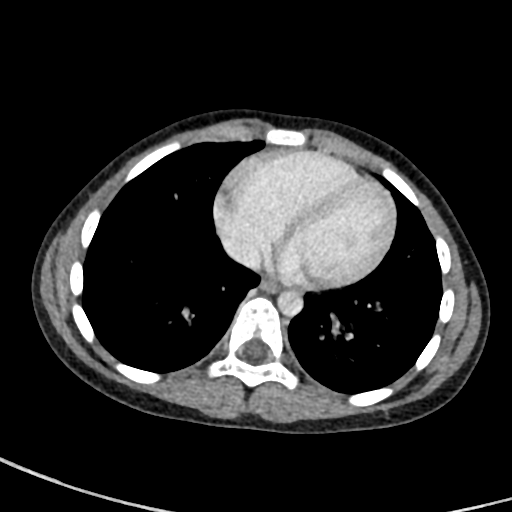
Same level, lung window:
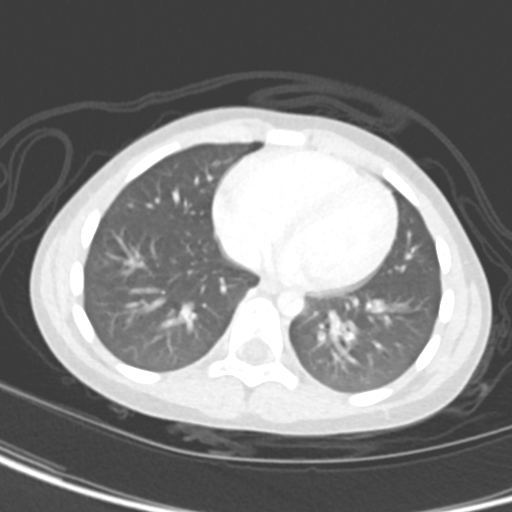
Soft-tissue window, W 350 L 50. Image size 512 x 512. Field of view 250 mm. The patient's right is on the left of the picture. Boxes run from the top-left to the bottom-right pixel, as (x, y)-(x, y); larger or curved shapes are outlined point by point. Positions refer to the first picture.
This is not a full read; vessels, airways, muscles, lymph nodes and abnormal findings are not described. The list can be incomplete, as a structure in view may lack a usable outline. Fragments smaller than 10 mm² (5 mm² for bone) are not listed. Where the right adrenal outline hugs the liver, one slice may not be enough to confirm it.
Transverse CT slice, female, 5 years old, contrast given.
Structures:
- Right lung: outline (255, 140) (262, 146) (244, 155) (219, 181) (211, 203) (211, 219) (213, 235) (225, 257) (257, 275) (257, 284) (241, 298) (223, 334) (192, 363) (170, 371) (151, 371) (125, 363) (104, 346) (84, 310) (84, 263) (100, 219) (129, 182) (163, 158) (196, 144) with a hole (185, 303) (189, 303) (196, 314) (192, 328) (189, 330) (182, 322) (164, 327) (162, 324) (176, 317)
- Heart: outline (284, 148) (310, 150) (343, 160) (376, 181) (391, 197) (395, 209) (392, 239) (379, 261) (360, 278) (328, 288) (299, 287) (243, 265) (223, 246) (214, 220) (214, 200) (220, 186) (245, 159) (260, 152)
- Spinal canal: outline (252, 339) (260, 340) (266, 348) (265, 358) (263, 361) (259, 363) (250, 363) (245, 359) (243, 355) (244, 345) (247, 341)
- Esophagus: (260, 280)-(280, 293)
- Left lung: outline (391, 188) (418, 210) (435, 243) (441, 282) (437, 316) (427, 342) (398, 377) (364, 391) (339, 391) (319, 381) (304, 368) (290, 342) (288, 329) (290, 323) (306, 309) (307, 297) (341, 296) (360, 285) (384, 260) (398, 227) (398, 207) with a hole (373, 299) (380, 299) (386, 309) (378, 314) (367, 310) (365, 304) with a hole (331, 309) (342, 321) (352, 321) (356, 327) (356, 338) (348, 346) (343, 339) (338, 340) (356, 361) (354, 364) (339, 353) (328, 337) (323, 344) (317, 345) (319, 325) (322, 323) (323, 330) (328, 331) (327, 313)
- Bones: (70, 262)-(82, 294); (73, 305)-(93, 341); (81, 211)-(99, 246); outline (120, 364) (139, 370) (151, 372) (157, 375) (158, 378) (151, 383) (142, 383) (135, 381) (124, 375) (117, 368) (117, 366); outline (174, 143) (178, 144) (177, 148) (165, 154) (133, 177) (129, 179) (127, 178) (134, 166) (146, 156) (160, 148); outline (256, 298) (267, 300) (277, 312) (281, 334) (280, 354) (276, 357) (260, 335) (253, 335) (243, 342) (233, 354) (240, 361) (252, 366) (278, 362) (296, 379) (292, 388) (275, 380) (267, 380) (251, 386) (232, 374) (211, 374) (211, 366) (224, 360) (230, 353) (229, 342) (232, 328) (242, 307); outline (272, 130) (282, 130) (300, 133) (304, 139) (302, 143) (295, 145) (275, 143) (268, 139) (268, 133); outline (380, 389) (389, 389) (391, 390) (391, 392) (384, 398) (369, 405) (355, 405) (350, 401) (350, 399) (357, 394); outline (386, 169) (396, 174) (410, 188) (418, 202) (417, 204) (412, 202) (384, 175) (384, 171); (416, 335)-(439, 369); (436, 238)-(450, 272); (440, 290)-(454, 321)
- Skin surface: outline (237, 108) (323, 118) (363, 130) (402, 153) (441, 194) (477, 258) (489, 297) (489, 327) (481, 355) (464, 385) (443, 406) (401, 425) (337, 433) (278, 433) (203, 425) (149, 414) (108, 397) (74, 374) (50, 347) (34, 311) (32, 273) (42, 240) (55, 218) (103, 167) (134, 143) (189, 116)